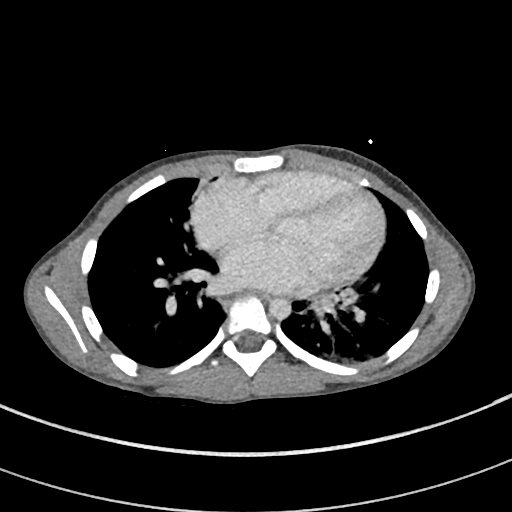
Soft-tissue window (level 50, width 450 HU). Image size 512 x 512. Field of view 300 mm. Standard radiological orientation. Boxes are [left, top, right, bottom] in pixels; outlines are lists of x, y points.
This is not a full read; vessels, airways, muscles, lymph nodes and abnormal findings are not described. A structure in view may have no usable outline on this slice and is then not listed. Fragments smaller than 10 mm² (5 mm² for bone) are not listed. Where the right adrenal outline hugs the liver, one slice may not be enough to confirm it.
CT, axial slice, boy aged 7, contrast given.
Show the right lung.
Outline 178,178 197,181 189,199 183,229 194,247 213,260 217,269 210,271 192,267 156,277 151,283 155,288 165,288 169,292 163,305 169,317 174,316 178,309 172,287 192,282 196,286 197,306 202,308 204,298 213,300 220,306 223,318 215,334 199,350 181,361 157,367 133,359 105,333 92,306 88,276 98,241 115,218 135,200 with a hole 158,256 164,260 163,266 155,262; about 55.0 cm² on this slice.
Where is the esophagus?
At [254, 291, 271, 299].
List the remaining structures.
- Spinal canal: [237, 330, 261, 351]
- Left lung: outline 293,314 307,318 309,321 309,326 312,329 318,328 330,340 331,350 328,352 321,349 313,350 309,348 304,348 291,339 282,329 282,323; outline 380,196 390,200 404,213 421,239 427,260 427,282 421,308 408,329 381,353 366,352 356,357 334,347 336,338 332,322 344,327 341,319 345,314 362,326 368,314 360,304 380,287 379,283 364,287 387,242 388,218; about 28.9 cm² on this slice
- Heart: outline 271,171 334,176 363,188 376,199 383,213 383,241 371,264 357,278 336,289 318,293 275,291 232,271 202,246 193,225 194,209 200,198 226,180; about 64.0 cm² on this slice
- Skeleton: outline 46,287 48,287 55,294 72,319 80,335 81,340 85,346 86,351 82,350 74,333 63,316 48,301 45,294; [81, 240, 96, 273]; outline 84,306 88,307 93,312 101,328 101,332 98,337 99,340 93,337 85,324 82,315 82,308; [111, 354, 136, 376]; outline 159,175 163,177 165,180 164,182 153,187 136,198 130,201 128,200 128,198 134,191; outline 220,329 223,332 223,338 200,363 192,365 187,369 176,373 171,373 173,369 208,345 215,338; outline 229,340 233,343 236,350 240,353 258,352 267,340 271,340 275,344 275,349 259,365 253,374 249,376 237,362 224,352 223,345; [229, 297, 270, 333]; [235, 156, 282, 172]; outline 276,325 279,326 280,330 289,340 306,352 322,360 341,366 354,368 356,372 348,375 333,374 311,366 304,360 296,357 291,353 280,341 276,334; outline 414,329 418,331 417,335 408,348 395,359 387,362 389,358 387,353 390,348 408,332; [407, 210, 426, 238]; [426, 270, 439, 302]
- Outer skin contour: outline 293,144 343,148 378,163 401,180 460,244 473,270 473,298 459,328 435,356 397,377 337,393 240,403 204,403 151,397 99,383 70,367 51,351 26,310 26,279 34,265 80,223 111,187 139,168 175,154 201,150 264,150